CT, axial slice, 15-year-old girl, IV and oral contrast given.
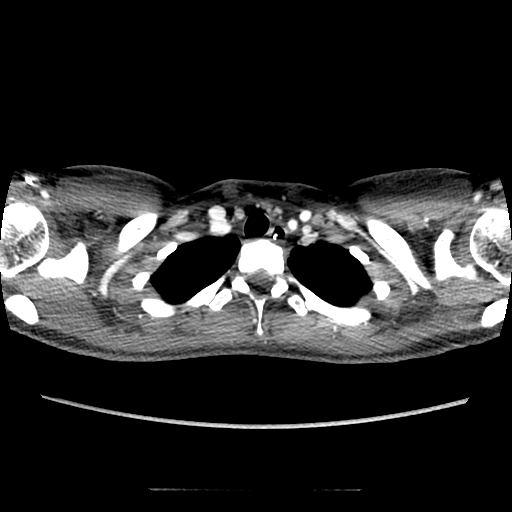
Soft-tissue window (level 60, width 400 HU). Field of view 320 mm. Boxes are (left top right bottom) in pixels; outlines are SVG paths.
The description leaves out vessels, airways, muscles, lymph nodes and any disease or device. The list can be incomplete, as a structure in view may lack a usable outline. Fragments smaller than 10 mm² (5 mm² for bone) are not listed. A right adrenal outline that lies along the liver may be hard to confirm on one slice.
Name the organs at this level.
Right lung, spinal canal, esophagus and left lung.
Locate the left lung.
Outline M317 242L332 244L346 250L365 272L371 286L352 303L340 305L322 298L292 272L288 264L292 251L298 246L306 248Z.
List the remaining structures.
Right lung: outline M232 230L244 241L235 263L222 276L178 305L167 303L154 292L149 282L151 274L179 244L202 233L221 235Z
Spinal canal: (249 268 271 291)
Esophagus: (266 221 289 243)
Skeleton: outline M16 202L35 207L45 220L49 239L45 258H62L79 243L85 247L87 271L80 283L68 277H43L38 270L41 260L12 277L3 275L0 266V224L6 207Z; (6 295 37 323); outline M148 212L154 214L156 217L155 223L151 230L127 250L121 252L118 251L120 233L124 226L139 215Z; (132 272 149 289); (142 298 173 317); (157 242 176 259); outline M220 279L222 281L218 288L220 290H230L231 297L219 309L213 310L205 304L196 307L189 305L188 302L196 294Z; (232 276 249 292); outline M257 240H266L271 242L278 246L282 251L283 270L280 276L285 281L287 288L277 297L272 295V288L278 277L275 274H270L262 268L252 272H244L241 271L238 266L242 247L249 242Z; (256 300 263 314); outline M300 287L306 288L321 300L332 306L338 308H362L368 312L369 316L364 322L357 325H343L331 321L326 316L313 309H310L304 315H300L288 302V300L292 296H303Z; (350 246 369 263); outline M370 220H378L383 222L405 241L417 267L429 283L428 287L421 286L404 274L403 271L392 260L387 251L370 233L368 228V222Z; (374 280 389 299); outline M445 230L450 231L452 234V238L449 244V251L451 256L459 266L465 267L470 265L473 268L475 272V277L473 279L454 275L444 279L437 278L434 246L440 235Z; (470 208 511 285); (482 299 506 325)
Outer skin contour: outline M81 164L118 166L146 172L183 192L233 178L295 182L336 191L361 178L398 170L449 168L488 172L498 179L510 212V301L498 332L488 341L432 357L396 363L334 364L260 355L125 362L96 359L51 347L20 334L8 318L1 298V211L14 174L22 166L52 169Z